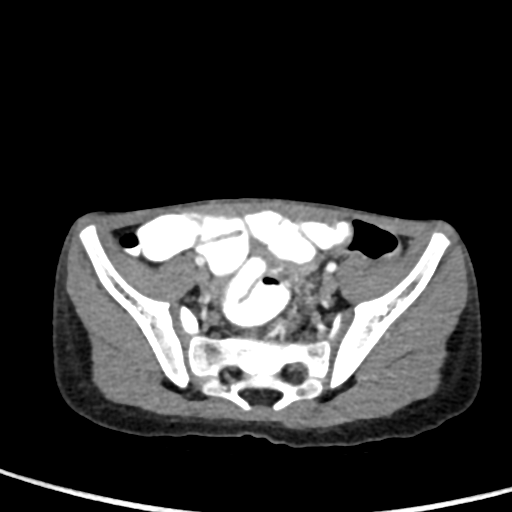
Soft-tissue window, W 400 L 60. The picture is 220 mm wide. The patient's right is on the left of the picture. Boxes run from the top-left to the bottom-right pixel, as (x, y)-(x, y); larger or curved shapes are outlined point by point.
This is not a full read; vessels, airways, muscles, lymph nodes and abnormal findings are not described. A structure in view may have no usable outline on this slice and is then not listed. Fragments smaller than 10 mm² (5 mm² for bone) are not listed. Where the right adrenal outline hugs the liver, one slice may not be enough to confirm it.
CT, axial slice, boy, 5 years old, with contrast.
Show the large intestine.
At (117, 232)-(141, 257); (211, 277)-(225, 303); outline (353, 216) (370, 220) (393, 232) (397, 236) (401, 246) (397, 255) (392, 259) (385, 261) (367, 261) (353, 253) (334, 255) (336, 250) (350, 238) (352, 232) (350, 218).
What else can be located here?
Small intestine: outline (262, 209) (275, 210) (299, 220) (348, 222) (350, 231) (347, 239) (326, 255) (315, 274) (291, 288) (293, 293) (284, 309) (257, 327) (239, 327) (224, 316) (222, 299) (228, 276) (210, 273) (200, 252) (186, 249) (163, 261) (152, 262) (143, 256) (142, 243) (136, 232) (144, 222) (169, 212) (197, 211) (238, 216)
Bones: outline (91, 225) (95, 228) (106, 257) (123, 280) (143, 296) (169, 304) (168, 312) (172, 328) (179, 340) (183, 364) (188, 375) (185, 386) (178, 385) (166, 375) (137, 322) (98, 277) (80, 238) (80, 233); (180, 307)-(197, 334); outline (194, 336) (209, 340) (250, 339) (282, 346) (327, 342) (327, 371) (322, 378) (316, 379) (321, 384) (321, 390) (312, 397) (303, 396) (277, 410) (274, 405) (284, 393) (275, 387) (247, 384) (240, 388) (237, 395) (247, 403) (249, 409) (221, 395) (206, 393) (189, 362) (188, 351) with a hole (297, 361) (307, 367) (307, 379) (299, 385) (283, 381) (279, 376) (281, 368) with a hole (225, 365) (237, 365) (245, 372) (245, 377) (223, 385) (218, 373); outline (434, 233) (443, 234) (449, 243) (425, 287) (387, 327) (352, 373) (338, 385) (331, 387) (334, 363) (342, 340) (354, 319) (355, 307) (362, 302) (383, 296) (398, 285) (415, 267); (330, 315)-(340, 337)
Skin surface: outline (248, 197) (317, 201) (344, 206) (370, 216) (429, 218) (450, 225) (469, 252) (481, 308) (482, 373) (477, 393) (468, 407) (419, 435) (336, 448) (288, 447) (242, 437) (138, 436) (103, 427) (74, 411) (58, 389) (51, 356) (54, 275) (62, 244) (73, 224) (81, 217) (98, 211) (136, 210) (198, 200)